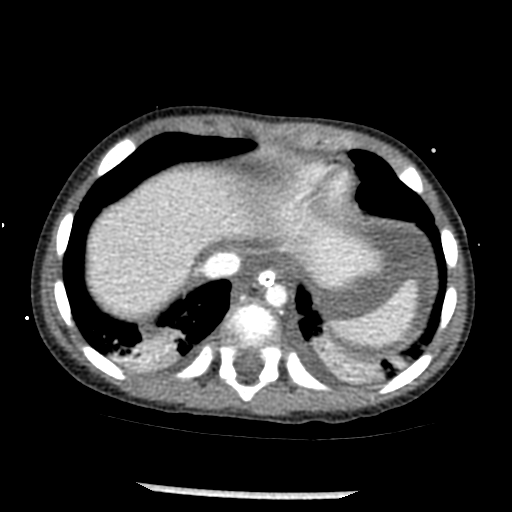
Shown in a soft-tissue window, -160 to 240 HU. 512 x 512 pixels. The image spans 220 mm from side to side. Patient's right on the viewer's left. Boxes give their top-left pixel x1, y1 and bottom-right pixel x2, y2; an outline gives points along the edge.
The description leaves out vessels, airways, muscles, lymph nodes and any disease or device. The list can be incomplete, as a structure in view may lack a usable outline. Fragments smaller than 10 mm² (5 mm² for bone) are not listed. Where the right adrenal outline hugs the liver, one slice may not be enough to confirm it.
Axial CT image, 3-year-old boy, IV contrast given.
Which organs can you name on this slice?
Spinal canal, right lung, left lung, heart, esophagus, liver and spleen.
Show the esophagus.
At x1=252 y1=264 x2=281 y2=287.
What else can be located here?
- Spinal canal: x1=234 y1=349 x2=262 y2=375
- Right lung: outline [168, 132, 238, 139, 249, 141, 252, 146, 219, 157, 175, 161, 147, 175, 99, 209, 90, 221, 83, 241, 83, 287, 100, 314, 132, 326, 137, 338, 125, 342, 116, 329, 108, 327, 101, 335, 101, 344, 93, 345, 74, 317, 64, 281, 64, 257, 74, 218, 98, 180, 144, 143]; outline [222, 280, 229, 283, 227, 308, 217, 324, 199, 340, 193, 341, 190, 339, 188, 337, 190, 332, 184, 331, 178, 325, 183, 318, 186, 318, 190, 314, 187, 309, 176, 315, 171, 323, 161, 323, 163, 316, 176, 304, 183, 302, 202, 287]
- Left lung: x1=296 y1=289 x2=317 y2=325; outline [353, 150, 370, 152, 383, 160, 396, 177, 426, 206, 439, 235, 442, 277, 432, 240, 416, 221, 380, 215, 361, 206, 357, 198, 357, 191, 362, 181, 356, 164, 350, 156]; x1=433 y1=292 x2=441 y2=321
- Heart: outline [305, 156, 333, 156, 351, 165, 356, 185, 351, 200, 342, 210, 329, 216, 318, 215, 277, 187, 278, 172, 293, 160]
- Liver: outline [190, 165, 222, 166, 250, 176, 310, 214, 363, 236, 381, 252, 381, 270, 373, 277, 361, 276, 345, 288, 325, 289, 276, 239, 225, 238, 207, 244, 197, 253, 184, 283, 155, 312, 128, 318, 106, 311, 93, 297, 87, 280, 87, 243, 95, 221, 103, 211, 148, 180]
- Spleen: outline [409, 279, 414, 279, 418, 285, 417, 305, 409, 328, 394, 343, 384, 347, 355, 345, 341, 339, 329, 325, 329, 320, 354, 318, 373, 310, 385, 302]
- Skeleton: x1=54 y1=281 x2=70 y2=324; x1=56 y1=214 x2=72 y2=254; x1=83 y1=347 x2=124 y2=379; outline [125, 140, 129, 140, 134, 145, 133, 150, 114, 166, 105, 172, 99, 174, 98, 169, 107, 153, 117, 144]; x1=178 y1=346 x2=211 y2=377; outline [223, 347, 230, 347, 234, 350, 231, 364, 235, 372, 234, 379, 238, 384, 248, 387, 253, 387, 260, 382, 259, 376, 265, 365, 265, 359, 262, 356, 262, 350, 266, 347, 277, 348, 280, 352, 280, 356, 276, 365, 277, 377, 274, 380, 269, 381, 263, 385, 248, 400, 243, 399, 238, 391, 220, 376, 220, 367, 222, 364, 222, 354, 220, 349]; x1=232 y1=305 x2=275 y2=343; outline [291, 353, 294, 353, 296, 355, 303, 368, 314, 379, 322, 384, 325, 387, 324, 389, 306, 387, 300, 385, 293, 380, 287, 366, 288, 357]; outline [424, 355, 430, 356, 429, 362, 426, 367, 416, 377, 410, 382, 396, 389, 384, 393, 381, 392, 381, 390, 395, 377]; x1=400 y1=167 x2=422 y2=192; x1=441 y1=288 x2=456 y2=327; x1=442 y1=230 x2=457 y2=266
- Outer skin contour: outline [178, 106, 211, 106, 271, 115, 344, 120, 394, 138, 423, 161, 459, 216, 469, 246, 474, 278, 473, 316, 466, 341, 453, 364, 435, 384, 415, 399, 370, 417, 343, 423, 283, 425, 168, 413, 131, 405, 88, 387, 58, 362, 39, 333, 31, 303, 32, 265, 48, 214, 71, 174, 103, 139, 140, 116]